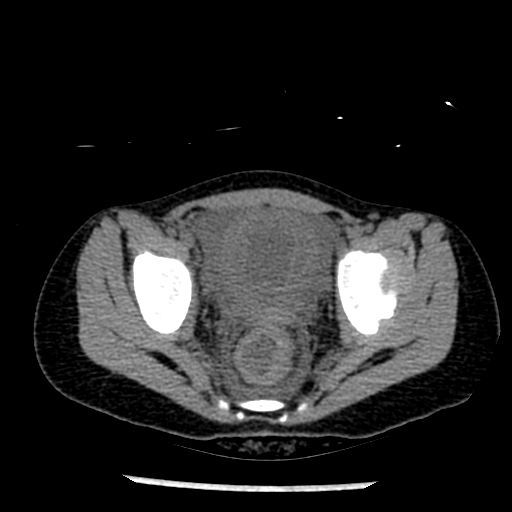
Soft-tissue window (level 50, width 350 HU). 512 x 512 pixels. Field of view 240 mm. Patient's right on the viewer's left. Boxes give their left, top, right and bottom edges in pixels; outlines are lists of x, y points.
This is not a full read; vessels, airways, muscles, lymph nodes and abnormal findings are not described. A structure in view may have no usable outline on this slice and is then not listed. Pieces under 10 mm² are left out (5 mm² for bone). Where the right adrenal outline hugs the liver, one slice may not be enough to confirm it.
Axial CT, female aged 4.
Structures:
The urinary bladder is at outline (254, 209) (290, 212) (307, 221) (317, 233) (321, 252) (317, 277) (309, 294) (293, 305) (272, 307) (247, 303) (229, 292) (222, 281) (218, 261) (219, 239) (235, 216). Rectum: outline (261, 326) (284, 328) (291, 335) (295, 344) (295, 361) (289, 375) (279, 385) (270, 388) (257, 387) (248, 383) (238, 373) (233, 359) (239, 341) (250, 330). The skeleton is at outline (147, 251) (155, 256) (178, 260) (189, 274) (191, 295) (186, 314) (180, 325) (169, 333) (155, 330) (147, 323) (136, 297) (133, 265) (136, 257); left=220, top=401, right=226, bottom=407; left=242, top=400, right=282, bottom=410; outline (353, 251) (378, 253) (385, 259) (386, 268) (380, 275) (379, 286) (384, 294) (391, 291) (395, 298) (393, 314) (388, 318) (381, 318) (378, 321) (376, 332) (372, 334) (360, 332) (351, 323) (340, 298) (339, 264) (347, 254). Outer skin contour at outline (244, 170) (291, 172) (364, 200) (429, 212) (452, 222) (469, 239) (491, 282) (499, 327) (477, 382) (461, 402) (406, 425) (354, 441) (340, 436) (306, 439) (266, 435) (194, 441) (105, 415) (65, 397) (52, 386) (36, 357) (34, 314) (46, 275) (68, 239) (91, 216) (106, 208) (149, 200) (216, 176).